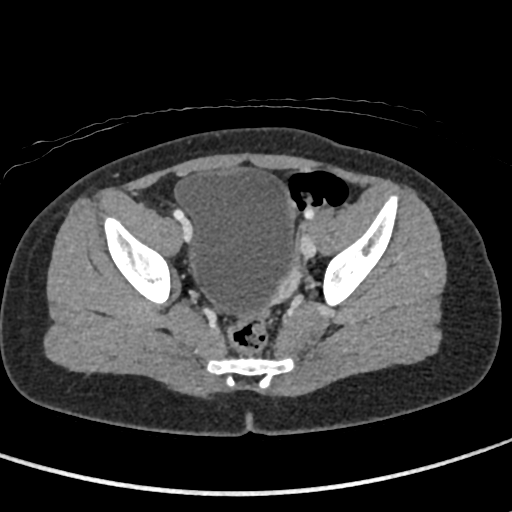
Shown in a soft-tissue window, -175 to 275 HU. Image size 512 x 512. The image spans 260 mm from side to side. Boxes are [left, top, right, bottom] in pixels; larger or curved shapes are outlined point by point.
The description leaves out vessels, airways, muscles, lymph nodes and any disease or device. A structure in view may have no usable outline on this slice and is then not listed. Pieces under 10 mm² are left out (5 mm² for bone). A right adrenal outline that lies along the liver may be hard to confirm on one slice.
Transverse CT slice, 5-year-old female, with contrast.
Structures:
Urinary bladder: outline 247,166 264,170 285,185 296,217 294,260 279,282 280,293 275,303 259,313 237,317 215,306 196,281 190,261 192,225 174,195 174,186 189,174; 35.9 cm²
Rectum: outline 268,311 270,312 270,314 264,322 267,331 267,342 262,351 256,354 249,354 235,350 228,341 226,331 227,327 235,323 239,319 257,316; 3.5 cm²
Uterus and cervix: [282, 269, 300, 298]
Large intestine: outline 313,170 327,170 341,176 347,182 350,189 349,197 346,202 339,207 311,207 297,213 285,175; 5.5 cm²
Bones: outline 109,219 116,220 139,242 156,252 165,261 169,272 169,292 165,300 155,302 143,295 118,268 108,247 106,222; outline 218,360 289,360 292,365 288,370 275,374 266,384 264,384 263,378 260,374 249,375 234,371 215,373 211,371 209,368 210,364 213,361; outline 392,198 397,202 395,216 389,240 382,254 349,295 338,303 328,302 324,293 324,277 329,264 366,232 384,205
Skin surface: outline 258,126 307,130 394,158 426,176 462,208 481,236 500,298 499,342 484,377 467,392 413,413 366,425 296,435 191,437 140,431 53,411 23,396 1,370 1,283 20,239 35,217 78,179 117,158 189,134